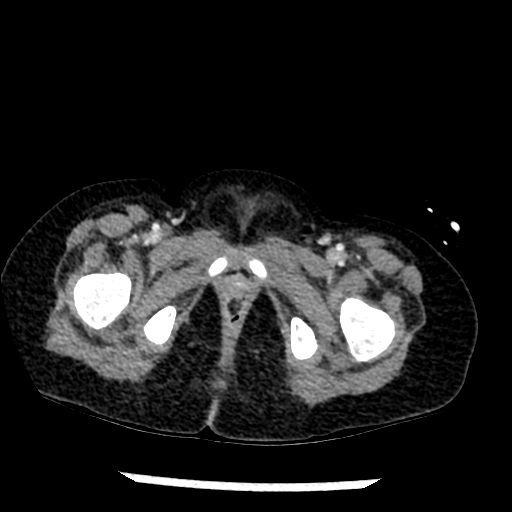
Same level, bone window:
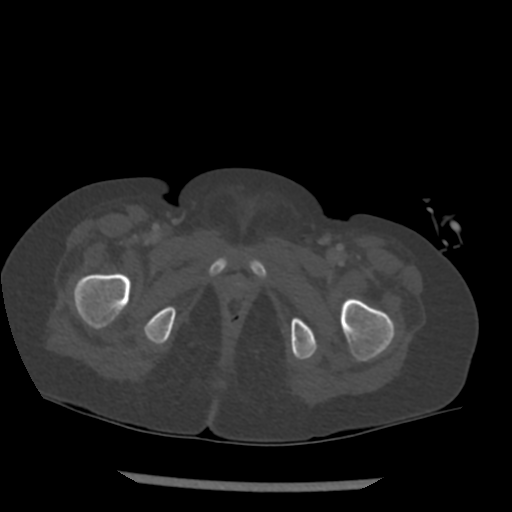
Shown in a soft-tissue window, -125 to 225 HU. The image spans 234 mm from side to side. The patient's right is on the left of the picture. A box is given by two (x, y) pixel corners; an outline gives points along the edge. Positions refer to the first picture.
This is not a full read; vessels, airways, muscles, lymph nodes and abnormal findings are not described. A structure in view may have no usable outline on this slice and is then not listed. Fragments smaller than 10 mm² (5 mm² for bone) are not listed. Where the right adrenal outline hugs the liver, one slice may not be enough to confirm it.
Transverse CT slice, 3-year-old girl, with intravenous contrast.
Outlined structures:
- Right proximal femur: (73, 273)-(130, 329)
- Rectum: (223, 294)-(246, 333)
- Left proximal femur: (339, 298)-(393, 360)
- Other bones: (144, 306)-(176, 344); (209, 258)-(226, 275); (250, 260)-(266, 277); (290, 317)-(317, 359)
- Outer skin contour: outline (222, 169) (253, 169) (281, 176) (303, 188) (330, 215) (337, 218) (372, 216) (393, 222) (427, 240) (450, 262) (473, 301) (477, 333) (465, 379) (446, 405) (429, 415) (394, 425) (341, 431) (287, 445) (251, 445) (211, 434) (163, 435) (111, 422) (79, 407) (55, 401) (41, 391) (20, 353) (1, 302) (1, 265) (24, 234) (60, 200) (92, 184) (143, 178) (176, 191) (203, 174)